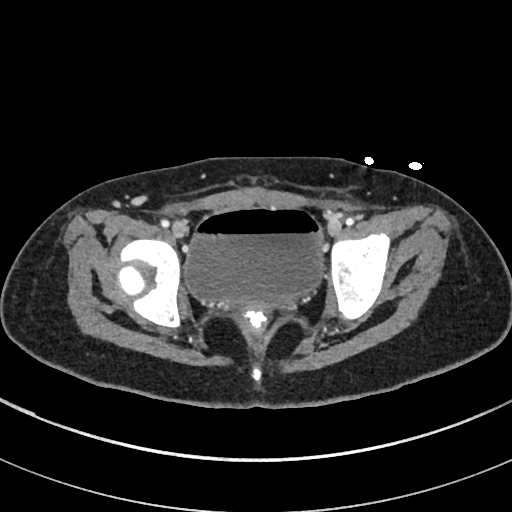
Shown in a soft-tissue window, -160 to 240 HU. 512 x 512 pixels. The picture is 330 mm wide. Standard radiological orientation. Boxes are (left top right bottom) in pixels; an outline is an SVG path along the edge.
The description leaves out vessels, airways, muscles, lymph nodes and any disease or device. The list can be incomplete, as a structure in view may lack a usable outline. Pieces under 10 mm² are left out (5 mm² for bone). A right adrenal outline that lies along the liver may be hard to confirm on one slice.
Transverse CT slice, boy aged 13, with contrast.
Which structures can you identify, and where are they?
The urinary bladder is at outline M244 207L297 208L317 220L323 233V274L313 289L273 303L203 300L190 292L184 279V265L196 227L215 212Z. The rectum is at outline M247 306H267L272 311L271 320L265 330L259 336H255L251 332L242 315L243 309Z. Right femoral head: outline M128 266L134 268L143 280L142 289L135 294L127 293L122 288L119 281L120 270L123 267Z. The other bones are at outline M136 240L165 242L177 257L179 281L176 305L179 324L174 327L153 322L142 316L134 308L136 300L156 288L158 272L156 266L138 258L125 261L121 259L122 250Z; (254 369 259 379); outline M372 234H385L389 239L381 287L373 303L361 315L349 318L338 307L332 279V249L339 241L362 239Z. Skin surface: outline M226 156L344 159L370 165L371 169L401 173L443 192L477 221L510 266V333L490 351L464 365L387 393L299 409H209L91 385L40 363L1 330V283L26 241L58 208L84 190L114 178Z.